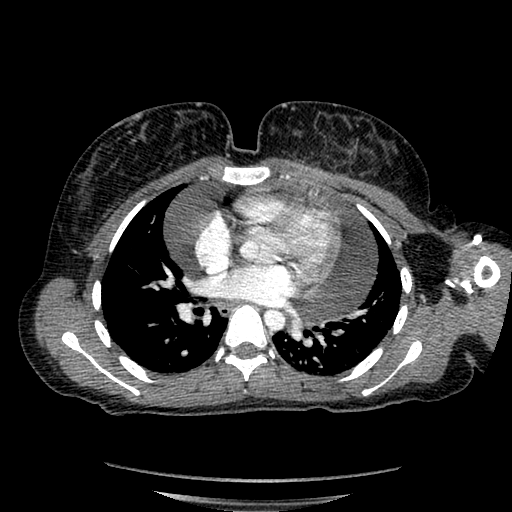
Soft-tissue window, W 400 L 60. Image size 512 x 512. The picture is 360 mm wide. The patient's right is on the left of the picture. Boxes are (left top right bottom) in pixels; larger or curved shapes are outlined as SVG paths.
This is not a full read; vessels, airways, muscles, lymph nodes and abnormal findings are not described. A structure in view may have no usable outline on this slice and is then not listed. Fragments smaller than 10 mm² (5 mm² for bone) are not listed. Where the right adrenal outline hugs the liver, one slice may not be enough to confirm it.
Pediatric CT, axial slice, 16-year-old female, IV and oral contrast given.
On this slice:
- Spinal canal: outline M242 343H250L254 345L256 348L255 354L251 357L246 358L237 355L235 353V348Z
- Right lung: outline M173 188L177 191L163 212L161 238L168 258L179 269V275L162 261L163 277L150 279L139 287L156 292L184 290L185 300L175 303V313L169 316L173 326L179 324L177 320L190 326L199 322L207 328L215 315L226 321L215 348L201 362L185 369H177L171 364L166 369H156L138 361L110 333L102 305V282L116 246L135 216Z with a hole M154 320L159 323L158 326L152 328L145 326L147 322Z with a hole M166 337L176 339L166 345L163 343Z with a hole M186 348L189 354L182 358L179 352Z
- Left lung: outline M377 235L391 250L401 281L399 308L390 329L364 358L340 373L315 375L294 368L279 354L272 337L282 331L310 346L314 340L323 339L321 330L327 323L361 315L364 311L361 306L376 275Z
- Heart: outline M266 183H293L317 190L330 201L339 221L340 243L335 263L323 283L300 299L266 303L230 295L210 279L196 254L198 226L210 206L233 190Z
- Esophagus: (219 302 234 316)
- Right breast: outline M179 102H206L217 106L230 125V150L188 161L146 183L117 206L84 253L76 254L69 250L58 232L56 213L64 186L80 157L105 130L122 119L148 108Z
- Left breast: outline M288 101L348 106L369 113L393 127L412 146L425 167L429 186L426 211L414 213L395 193L378 185L301 161L260 155L257 138L262 119L271 108Z
- Bones: outline M67 331H70L75 335L78 339L80 347L86 353L89 354L102 368L119 380L134 387L139 391V394L136 395L117 382H115L101 372L82 353L73 350L67 346L61 340L62 335Z; outline M97 281L100 285V304L99 307L96 309L93 306L91 295L93 286Z; outline M97 320L102 324L108 333L110 342L109 346H106L97 334L94 325Z; outline M142 201L144 204L130 219L113 248L110 250V243L120 224L129 212Z; outline M121 356H125L137 364L151 381L145 382L143 380L138 379L130 373L121 364Z; (216 348 223 361); outline M227 166L236 168L266 167L269 170V175L262 181L255 184L243 185L232 183L222 179L224 175V169Z; outline M247 305L259 316L262 323L263 331L266 334V343L262 348L254 345L251 342L245 341L233 348L226 343L225 337L228 331L231 316L235 313L236 310Z; outline M231 354L240 359H251L259 355H263L267 361L253 369L249 377L245 380L243 378V374L234 365L226 363V357Z; outline M378 348L381 349L382 353L378 360L371 367L356 378L349 380L342 379L349 376L359 363Z; outline M358 204L363 206L370 212L382 225L390 237L389 243L386 241L375 225L358 209Z; outline M416 340H418L422 346V350L419 355L412 362L400 367L388 380L380 386L367 395H364L362 393L363 390L376 386L390 376L404 359L411 344Z; outline M403 306L407 308L406 318L401 329L397 333H394L393 325L400 309Z; outline M403 268H405L408 271L411 277L412 285L408 292L405 291L402 284L400 272Z; outline M483 255H486L493 260L500 269L499 279L489 288L481 287L473 280V269Z
- Skin surface: outline M296 100L342 104L384 121L399 132L418 154L425 167L434 202L464 222L487 224L510 235V296L497 339L484 366L461 390L442 399L406 401L346 413L309 409L217 415H160L154 412L115 415L50 388L24 354L18 316L26 292L42 269L52 218L64 184L86 148L123 118L147 108L178 102H205L216 106L227 118L235 141L246 148L256 140L260 123L269 110Z